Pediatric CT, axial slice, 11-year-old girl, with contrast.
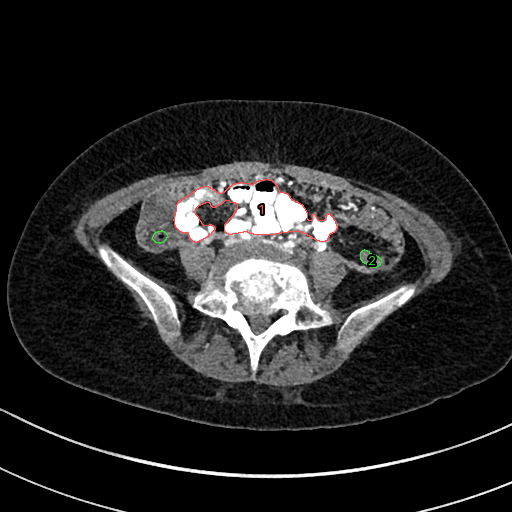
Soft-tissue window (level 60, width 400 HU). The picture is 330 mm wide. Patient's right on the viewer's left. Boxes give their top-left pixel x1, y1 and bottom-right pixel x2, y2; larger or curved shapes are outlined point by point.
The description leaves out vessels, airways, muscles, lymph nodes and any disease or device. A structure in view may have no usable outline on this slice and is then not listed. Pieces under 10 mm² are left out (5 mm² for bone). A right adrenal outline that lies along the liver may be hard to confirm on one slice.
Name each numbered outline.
1: small bowel
2: large bowel
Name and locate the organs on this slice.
Large bowel at x1=152 y1=230 x2=167 y2=243; outline [364, 249, 378, 256, 381, 259, 381, 262, 378, 266, 371, 267, 362, 262, 360, 259, 360, 252]. The small bowel is at outline [264, 179, 272, 180, 280, 192, 287, 193, 302, 204, 309, 220, 312, 214, 323, 220, 329, 213, 335, 220, 336, 230, 325, 241, 316, 240, 300, 231, 275, 234, 244, 231, 228, 234, 224, 231, 224, 224, 237, 207, 236, 203, 228, 200, 215, 207, 206, 202, 195, 209, 204, 225, 215, 227, 207, 237, 194, 242, 186, 232, 175, 227, 173, 219, 177, 202, 196, 189, 208, 186, 221, 193, 235, 183, 252, 184]. Bone: outline [102, 248, 111, 249, 127, 264, 167, 293, 175, 307, 175, 312, 180, 323, 179, 330, 176, 333, 169, 334, 164, 332, 139, 293, 116, 276, 108, 267, 100, 254]; outline [250, 259, 286, 264, 299, 270, 305, 279, 310, 299, 329, 318, 322, 325, 275, 334, 261, 350, 255, 367, 240, 331, 222, 318, 194, 305, 199, 295, 205, 297, 215, 290, 225, 294, 227, 272, 236, 264] with a hole [245, 301, 274, 310, 282, 309, 285, 313, 265, 331, 256, 334, 237, 309]; outline [402, 288, 412, 291, 406, 300, 385, 316, 364, 328, 352, 343, 348, 345, 341, 345, 338, 342, 338, 331, 353, 312]. Body surface (skin) at outline [202, 100, 294, 100, 360, 110, 399, 124, 439, 151, 477, 191, 510, 244, 510, 364, 453, 397, 401, 417, 345, 429, 303, 431, 230, 429, 183, 421, 95, 395, 42, 369, 20, 343, 10, 320, 6, 298, 10, 263, 30, 214, 62, 171, 108, 133, 150, 112].